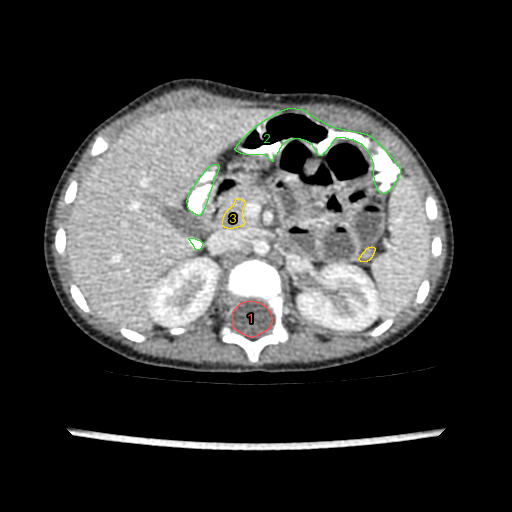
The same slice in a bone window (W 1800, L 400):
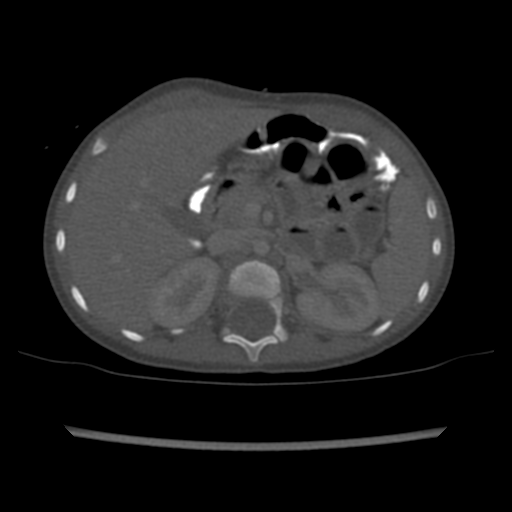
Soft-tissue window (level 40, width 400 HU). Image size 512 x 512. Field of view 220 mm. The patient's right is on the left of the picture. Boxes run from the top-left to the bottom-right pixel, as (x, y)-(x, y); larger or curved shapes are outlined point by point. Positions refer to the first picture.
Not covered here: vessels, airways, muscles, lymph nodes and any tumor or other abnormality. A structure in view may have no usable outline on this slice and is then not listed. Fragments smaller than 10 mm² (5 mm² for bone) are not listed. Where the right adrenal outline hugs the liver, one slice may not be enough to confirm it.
Pediatric CT, axial slice, male, 2 years old, with intravenous and oral contrast.
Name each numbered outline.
1: spinal canal
2: large intestine
3: pancreas
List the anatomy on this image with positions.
- Spinal canal: outline (245, 301) (260, 302) (266, 306) (271, 312) (271, 326) (267, 330) (253, 337) (247, 336) (239, 332) (232, 325) (232, 312) (240, 303)
- Liver: outline (188, 109) (262, 109) (268, 113) (206, 162) (178, 204) (162, 206) (162, 218) (192, 249) (184, 259) (165, 269) (148, 289) (146, 310) (150, 325) (137, 328) (113, 323) (93, 308) (70, 267) (68, 224) (76, 195) (88, 172) (129, 128) (157, 114)
- Gallbladder: outline (167, 205) (175, 206) (197, 220) (202, 226) (201, 233) (199, 235) (192, 235) (185, 233) (174, 226) (165, 217) (163, 213) (163, 208)
- Spleen: outline (407, 178) (414, 183) (425, 213) (429, 231) (429, 255) (421, 281) (410, 302) (394, 316) (383, 320) (380, 294) (371, 266) (390, 250) (390, 199) (397, 182)
- Stomach: (239, 184)-(268, 202)
- Pancreas: (222, 198)-(245, 228); (358, 246)-(375, 261)
- Duodenum: outline (232, 174) (240, 178) (241, 187) (235, 195) (231, 204) (223, 211) (218, 227) (212, 229) (206, 224) (205, 221) (206, 210) (212, 192) (216, 183) (221, 178) (226, 175); outline (293, 222) (308, 223) (314, 225) (317, 228) (319, 233) (319, 246) (317, 253) (314, 256) (309, 257) (302, 254) (285, 238) (283, 229) (287, 224)
- Small intestine: outline (338, 139) (351, 140) (367, 153) (373, 186) (379, 194) (385, 195) (386, 213) (381, 236) (373, 245) (367, 246) (352, 261) (324, 262) (319, 253) (319, 228) (301, 220) (283, 223) (268, 188) (230, 172) (227, 165) (236, 156) (264, 156) (272, 163) (282, 147) (292, 140) (308, 143) (315, 154) (322, 157)
- Large intestine: outline (212, 164) (218, 164) (219, 169) (209, 193) (205, 208) (200, 215) (197, 215) (188, 209) (186, 202) (187, 196) (199, 177); (188, 238)-(202, 249); outline (287, 108) (305, 110) (331, 126) (364, 133) (374, 138) (400, 168) (400, 174) (392, 188) (385, 193) (377, 190) (370, 155) (360, 143) (344, 137) (337, 137) (322, 155) (318, 155) (309, 142) (299, 138) (290, 139) (273, 156) (273, 161) (264, 154) (243, 154) (234, 149) (256, 125)
- Right kidney: outline (199, 257) (213, 260) (220, 268) (217, 286) (207, 308) (195, 320) (179, 326) (170, 327) (154, 321) (150, 315) (148, 303) (151, 289) (173, 268)
- Left kidney: outline (335, 263) (349, 263) (359, 267) (377, 291) (379, 299) (377, 318) (363, 329) (343, 330) (328, 327) (304, 317) (298, 311) (296, 296) (310, 289) (321, 290) (332, 299) (340, 312) (346, 311) (346, 301) (342, 291) (320, 275) (320, 269) (323, 266)
- Bones: (55, 228)-(66, 253); (65, 181)-(77, 203); (70, 285)-(89, 311); (91, 137)-(107, 155); (121, 328)-(144, 342); outline (249, 260) (264, 262) (277, 272) (280, 280) (280, 292) (277, 295) (282, 300) (280, 322) (287, 334) (284, 341) (265, 345) (260, 350) (256, 361) (252, 361) (247, 352) (237, 343) (229, 343) (223, 340) (225, 328) (231, 333) (238, 334) (254, 342) (271, 334) (276, 324) (276, 314) (266, 299) (259, 296) (239, 295) (228, 288) (231, 271) (237, 265); (371, 319)-(392, 336); (416, 280)-(429, 303); (425, 197)-(437, 219); (431, 237)-(441, 256)
- Skin surface: outline (179, 79) (206, 79) (276, 93) (343, 96) (376, 110) (407, 137) (441, 189) (453, 234) (452, 263) (445, 287) (435, 306) (414, 330) (378, 353) (338, 367) (296, 373) (207, 374) (154, 367) (128, 359) (95, 341) (71, 319) (54, 290) (44, 253) (46, 215) (57, 182) (75, 151) (97, 126) (145, 92)